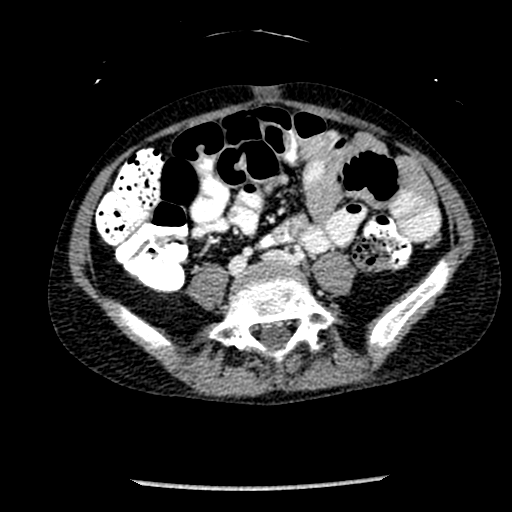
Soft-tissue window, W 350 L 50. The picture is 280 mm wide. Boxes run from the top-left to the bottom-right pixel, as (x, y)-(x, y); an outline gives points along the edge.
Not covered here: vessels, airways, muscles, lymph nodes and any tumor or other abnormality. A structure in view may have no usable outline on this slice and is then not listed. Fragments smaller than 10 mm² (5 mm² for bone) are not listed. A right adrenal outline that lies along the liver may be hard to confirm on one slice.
CT, axial slice, girl, 9 years old.
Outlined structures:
Large intestine at outline (147, 147) (191, 163) (197, 174) (197, 188) (184, 208) (187, 257) (181, 263) (183, 283) (173, 291) (154, 289) (132, 275) (121, 265) (114, 247) (103, 240) (96, 227) (98, 204) (112, 187) (120, 169) (135, 152); outline (377, 212) (381, 212) (390, 218) (395, 225) (397, 234) (407, 240) (412, 247) (412, 256) (409, 263) (395, 271) (385, 273) (364, 271) (353, 260) (353, 247) (362, 234) (366, 222). Small intestine: outline (262, 105) (280, 107) (292, 113) (306, 111) (318, 114) (325, 119) (329, 130) (349, 139) (356, 131) (367, 132) (379, 139) (391, 156) (408, 156) (415, 160) (436, 193) (441, 214) (439, 231) (431, 238) (415, 243) (398, 231) (390, 214) (368, 205) (366, 216) (345, 249) (330, 247) (324, 252) (312, 253) (297, 241) (260, 247) (261, 236) (293, 213) (299, 211) (310, 222) (314, 220) (302, 189) (306, 162) (291, 167) (283, 161) (281, 164) (287, 182) (265, 196) (255, 233) (245, 235) (236, 225) (231, 225) (225, 233) (212, 232) (194, 238) (190, 233) (189, 207) (199, 189) (198, 170) (192, 161) (171, 153) (173, 139) (195, 124). Bones: outline (122, 308) (152, 328) (161, 335) (169, 344) (155, 346) (150, 341) (145, 340) (134, 332) (122, 317); outline (277, 279) (293, 280) (304, 287) (314, 301) (333, 318) (317, 331) (317, 348) (302, 339) (282, 354) (280, 359) (274, 354) (286, 348) (301, 324) (299, 318) (252, 324) (248, 331) (262, 345) (263, 350) (248, 345) (239, 348) (210, 337) (213, 329) (226, 319) (231, 305) (239, 299) (238, 294) (241, 291); outline (441, 262) (443, 262) (448, 269) (442, 286) (407, 318) (390, 341) (382, 346) (377, 341) (373, 343) (371, 342) (370, 337) (377, 323) (389, 311) (414, 292). The skin surface is at outline (288, 82) (334, 86) (383, 106) (415, 129) (457, 173) (485, 220) (499, 261) (499, 300) (485, 333) (463, 354) (421, 375) (378, 387) (282, 405) (244, 405) (153, 395) (114, 383) (89, 369) (62, 344) (48, 309) (48, 279) (56, 239) (70, 202) (86, 174) (130, 126) (178, 98) (224, 85).